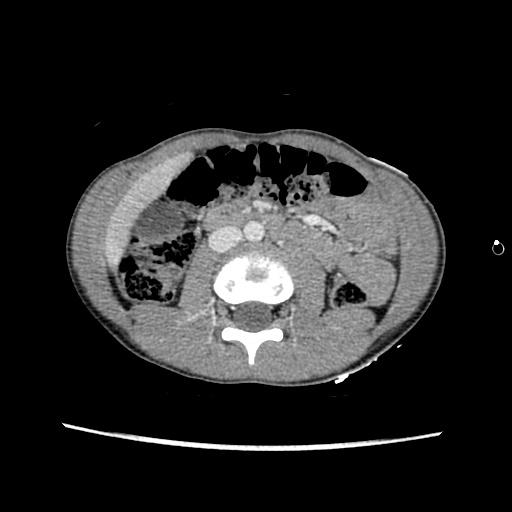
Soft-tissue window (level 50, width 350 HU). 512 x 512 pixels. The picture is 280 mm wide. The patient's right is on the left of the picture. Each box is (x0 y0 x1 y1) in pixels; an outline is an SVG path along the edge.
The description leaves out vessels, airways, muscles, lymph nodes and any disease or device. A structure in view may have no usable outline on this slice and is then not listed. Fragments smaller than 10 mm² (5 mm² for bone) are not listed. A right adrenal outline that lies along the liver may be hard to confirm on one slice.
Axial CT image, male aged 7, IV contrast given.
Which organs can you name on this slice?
Liver, large bowel, gallbladder, duodenum and small bowel.
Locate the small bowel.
Outline M369 191L377 192L386 203L397 235L392 264L395 282L390 296L380 305L372 302L368 291L356 278L329 265L287 236L289 226L299 223L349 245L351 242L333 220L303 209V206L330 200H354L364 197Z.
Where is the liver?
Outline M188 152H191L192 156L186 164L171 182L148 202L135 217L119 259L112 270L106 256V234L110 218L116 206L132 186L150 170L172 157Z.
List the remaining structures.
- Large bowel: outline M243 141L284 142L320 152L358 169L368 178L370 186L358 197L323 198L285 207L251 195L211 206L201 216L193 255L172 299L162 304L126 299L116 284L115 270L132 236L144 242H164L175 238L186 228L184 210L160 199L161 194L199 151Z; outline M342 278L352 279L368 294L369 304L367 306L351 308H334L331 306L329 302L330 292L334 284Z
- Gallbladder: outline M156 203L172 204L183 213V227L175 236L161 240H151L142 238L136 234L135 225L138 218L145 209Z
- Duodenum: outline M215 213H240L245 214L248 218L241 223H225L211 229H205L203 227L204 218L210 214Z; outline M262 213H273L283 218L284 225L280 233L275 234L268 230L266 223L258 218V215Z
- Bone: outline M244 257L248 259L249 263L246 266L245 273L240 277L242 280L252 283H264L269 280L270 265L274 264L278 268H282L289 277L293 289L290 296L277 303H266L259 300L230 303L220 297L214 289V284L222 268L236 258Z; outline M227 327H232L246 332L254 333L262 330L278 328L282 332V338L279 341H263L258 346L253 357V363L251 364L248 361V353L246 347L240 341L225 340L221 336L222 331Z
- Body surface (skin): outline M201 128H222L250 134L290 129L323 132L397 168L419 187L441 223L445 265L430 305L394 346L362 369L330 383L295 387L217 384L185 377L146 361L123 346L95 319L74 288L66 259L68 226L76 204L88 185L107 167L171 136Z